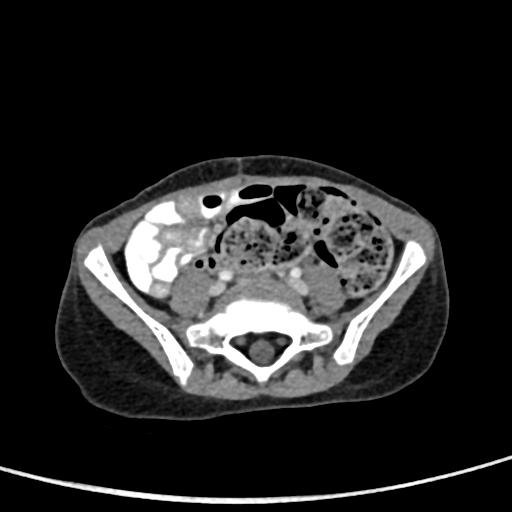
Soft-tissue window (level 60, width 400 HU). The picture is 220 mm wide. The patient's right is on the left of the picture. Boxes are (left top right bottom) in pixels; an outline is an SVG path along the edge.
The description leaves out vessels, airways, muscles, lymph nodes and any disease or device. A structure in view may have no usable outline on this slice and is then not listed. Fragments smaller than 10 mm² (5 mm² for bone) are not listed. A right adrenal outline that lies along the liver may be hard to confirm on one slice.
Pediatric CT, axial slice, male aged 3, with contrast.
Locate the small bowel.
Outline M254 182L269 183L271 193L228 205L209 232L205 252L193 256L179 271L169 295L165 298L148 295L153 282L150 265L127 238L141 217L169 198L220 191Z.
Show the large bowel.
Outline M127 242L131 243L133 249L148 265V270L151 275V282L146 292L137 288L132 283L128 275L124 257V247Z; outline M292 183H326L344 188L384 222L392 243V258L378 288L362 297H350L344 292L335 272L311 256H303L285 267L253 273L237 271L219 258V270L214 275L193 266L196 257L214 254L209 247L210 236L227 208L240 202L267 198L275 186Z.
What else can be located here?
- Bone: outline M98 246H101L112 271L131 299L144 313L161 324L172 335L192 363L191 370L184 384L174 373L163 346L151 328L85 265L84 261L88 254Z; outline M244 298L285 305L309 322L327 326L331 331V338L322 345L294 354L262 381L222 353H211L204 347L190 344L186 333L189 327L205 323L223 313L231 303Z with a hole M250 330L286 333L293 342L273 365L258 367L228 343L234 335Z; outline M410 241L419 245L425 256L424 262L406 278L373 313L361 333L352 360L343 364L338 363L334 354L344 340L350 322L369 307L389 285L399 267L406 246Z
- Body surface (skin): outline M248 155L293 156L337 168L405 202L429 221L441 245L449 300L445 332L433 361L404 388L366 401L255 411L200 421L130 419L98 408L80 392L67 373L55 342L58 305L78 236L95 217L180 168L213 158Z